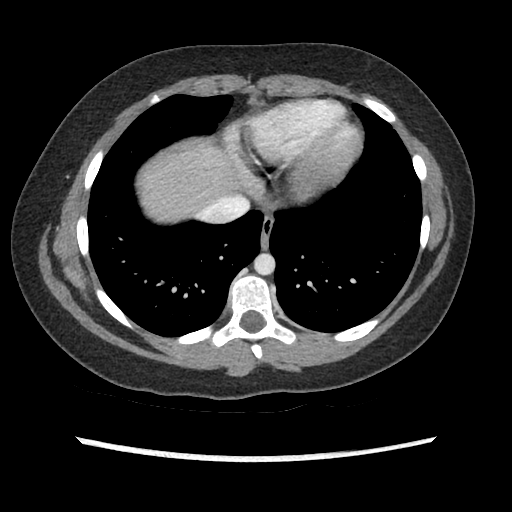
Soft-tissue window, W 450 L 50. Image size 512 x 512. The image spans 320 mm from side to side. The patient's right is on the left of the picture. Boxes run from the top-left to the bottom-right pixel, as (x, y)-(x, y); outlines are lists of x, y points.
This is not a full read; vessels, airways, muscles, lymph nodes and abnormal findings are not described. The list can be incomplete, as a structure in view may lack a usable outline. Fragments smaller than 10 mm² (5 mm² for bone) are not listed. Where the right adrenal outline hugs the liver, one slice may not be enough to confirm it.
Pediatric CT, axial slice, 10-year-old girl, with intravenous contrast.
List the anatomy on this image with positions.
Spinal canal at outline (248, 310) (257, 311) (262, 315) (265, 321) (263, 327) (255, 333) (248, 332) (239, 324) (242, 315). Right lung: outline (177, 94) (197, 98) (226, 95) (230, 97) (231, 104) (210, 133) (179, 137) (156, 149) (137, 166) (131, 178) (131, 191) (139, 215) (151, 226) (163, 230) (189, 222) (215, 226) (229, 224) (252, 210) (260, 212) (263, 220) (259, 250) (230, 281) (225, 302) (215, 320) (182, 335) (161, 335) (139, 325) (106, 292) (90, 255) (88, 206) (92, 185) (110, 149) (141, 114). Left lung at outline (354, 105) (362, 106) (384, 120) (395, 131) (411, 159) (421, 192) (419, 245) (403, 284) (380, 311) (339, 331) (319, 331) (296, 322) (282, 308) (276, 295) (276, 259) (270, 250) (270, 235) (278, 212) (309, 208) (343, 185) (356, 196) (361, 194) (361, 188) (347, 180) (353, 168) (360, 163) (366, 142) (366, 130) with a hole (309, 279) (314, 284) (318, 291) (317, 292) (305, 284). Heart: outline (320, 97) (341, 102) (357, 118) (364, 134) (360, 154) (335, 186) (298, 203) (286, 203) (272, 210) (261, 207) (242, 191) (235, 162) (220, 136) (222, 129) (244, 114) (275, 102). Esophagus at outline (266, 215) (273, 217) (273, 221) (268, 234) (268, 248) (266, 251) (262, 251) (261, 231). Liver at outline (198, 135) (213, 137) (225, 148) (237, 172) (240, 191) (215, 199) (181, 221) (162, 224) (151, 220) (142, 211) (136, 197) (135, 181) (140, 168) (168, 146). Bones: outline (81, 218) (85, 219) (87, 225) (87, 250) (84, 254) (81, 252) (79, 248) (76, 235) (77, 223); outline (99, 152) (101, 152) (101, 162) (91, 184) (87, 188) (84, 183) (85, 174) (90, 162); outline (98, 290) (102, 291) (121, 311) (130, 326) (122, 323) (115, 318) (103, 306) (97, 295); (147, 96)-(158, 105); outline (204, 328) (209, 328) (210, 330) (208, 337) (191, 344) (183, 344) (179, 342) (178, 340) (182, 336); outline (246, 276) (255, 276) (265, 282) (269, 291) (273, 318) (280, 326) (294, 334) (295, 339) (291, 343) (288, 344) (277, 338) (267, 336) (262, 338) (238, 337) (228, 340) (220, 346) (214, 344) (212, 341) (213, 335) (223, 328) (233, 315) (231, 289) (234, 282) with a hole (248, 309) (255, 309) (260, 312) (266, 320) (266, 325) (256, 333) (248, 333) (239, 326) (238, 323) (242, 313); (251, 345)-(261, 357); outline (376, 320) (376, 324) (365, 335) (360, 338) (344, 342) (339, 341) (335, 338) (335, 336) (341, 332) (366, 322); outline (366, 100) (375, 101) (386, 107) (393, 114) (394, 120) (388, 121) (380, 116) (368, 106) (365, 102); (413, 155)-(426, 179); (420, 216)-(430, 247). Skin surface at outline (291, 42) (339, 44) (381, 58) (423, 92) (455, 135) (471, 175) (474, 217) (463, 273) (446, 313) (433, 332) (404, 358) (369, 377) (333, 389) (209, 399) (158, 395) (110, 383) (81, 365) (54, 341) (33, 314) (20, 289) (11, 256) (11, 226) (16, 204) (32, 169) (75, 105) (107, 76) (138, 58) (171, 48) (203, 44).